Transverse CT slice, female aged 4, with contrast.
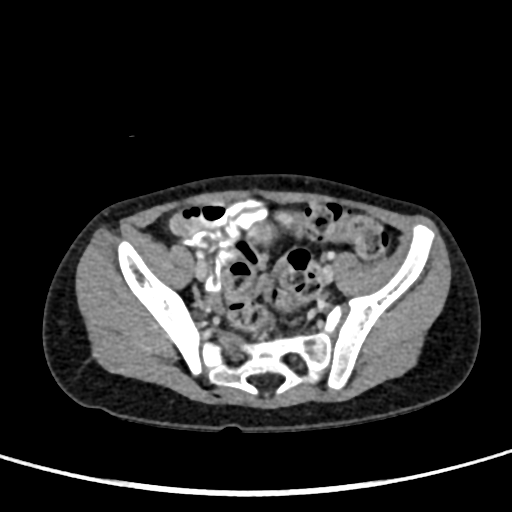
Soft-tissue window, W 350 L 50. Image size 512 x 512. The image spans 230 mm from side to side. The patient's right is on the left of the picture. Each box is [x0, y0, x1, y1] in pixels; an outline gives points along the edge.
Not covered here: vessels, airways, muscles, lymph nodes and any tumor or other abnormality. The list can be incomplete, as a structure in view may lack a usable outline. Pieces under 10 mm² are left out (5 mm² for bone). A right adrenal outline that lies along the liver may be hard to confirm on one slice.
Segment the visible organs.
The small intestine is at outline 246,198 258,199 273,210 293,208 294,220 285,230 267,218 254,222 243,237 232,243 237,256 220,271 221,291 208,291 204,287 209,271 206,254 201,249 180,241 170,230 168,219 186,206 230,203. Large intestine: outline 265,220 271,222 278,232 277,238 269,246 268,270 273,268 281,254 296,244 308,248 313,253 314,261 321,266 321,295 297,311 275,309 261,295 257,298 247,295 224,298 223,270 239,257 234,243 242,240 252,226; outline 313,200 339,202 382,222 392,235 388,250 378,259 367,261 360,258 349,243 317,243 296,237 290,232 291,226 295,223 295,213 302,205. The rectum is at [225, 298, 270, 333]. Bones at outline 124,241 135,250 146,267 183,302 199,336 198,356 201,370 198,373 195,374 190,369 179,348 125,280 118,253 118,248; outline 322,333 329,338 330,344 327,364 315,372 317,377 313,379 303,356 297,351 283,353 278,359 279,362 301,380 279,393 278,389 286,381 286,376 279,371 266,369 248,374 244,379 256,390 256,393 251,393 238,387 211,381 210,372 215,367 208,366 203,358 205,344 217,347 221,364 235,373 252,359 252,354 247,346 253,347 261,343 309,337; [325, 307, 340, 331]; outline 418,225 425,226 433,233 421,271 378,316 365,336 344,383 339,388 331,387 329,378 334,349 340,330 351,310 350,300 379,291 395,276 408,255 414,228. The skin surface is at outline 249,173 293,173 333,180 419,205 444,223 469,267 480,313 477,354 469,373 454,392 435,404 387,419 346,427 275,433 188,431 143,425 84,407 65,393 46,361 42,339 43,314 54,274 86,224 105,208 128,198 203,178.